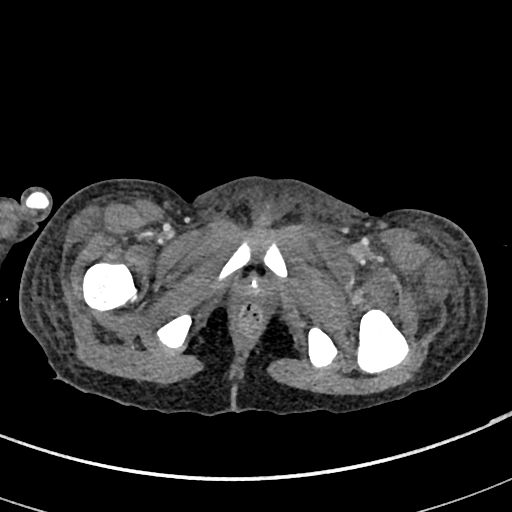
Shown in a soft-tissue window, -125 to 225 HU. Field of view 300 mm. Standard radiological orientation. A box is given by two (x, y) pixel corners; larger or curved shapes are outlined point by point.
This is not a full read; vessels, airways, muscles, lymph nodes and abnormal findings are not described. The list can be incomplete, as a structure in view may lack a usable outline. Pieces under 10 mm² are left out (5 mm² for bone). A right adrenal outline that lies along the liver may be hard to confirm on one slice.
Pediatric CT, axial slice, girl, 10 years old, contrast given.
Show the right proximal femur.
At (83, 262)-(137, 311).
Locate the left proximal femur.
Outline (376, 308) (386, 313) (406, 339) (410, 349) (406, 357) (395, 367) (381, 373) (368, 373) (357, 365) (359, 325) (362, 316) (367, 311).
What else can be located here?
Rectum: (237, 300)-(263, 339)
Other bones: (26, 192)-(47, 207); (158, 315)-(191, 347); outline (242, 245) (247, 246) (249, 250) (249, 258) (243, 265) (223, 277) (221, 275) (222, 269); outline (273, 245) (276, 247) (285, 265) (286, 274) (284, 276) (281, 276) (273, 271) (264, 260) (268, 250); (308, 328)-(336, 366)
Skin surface: outline (249, 176) (305, 182) (372, 213) (419, 209) (456, 224) (475, 246) (487, 285) (485, 326) (473, 352) (437, 385) (397, 401) (351, 413) (165, 413) (122, 405) (84, 393) (59, 380) (20, 315) (18, 294) (26, 248) (16, 247) (1, 261) (1, 196) (15, 196) (31, 188) (40, 188) (56, 200) (62, 200) (96, 182) (133, 178) (157, 182) (185, 198) (191, 198) (225, 182)